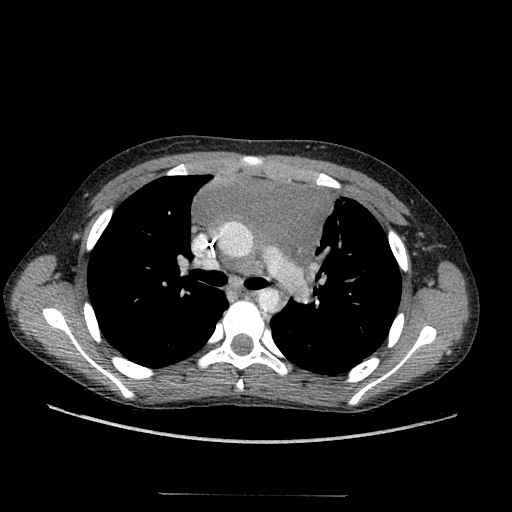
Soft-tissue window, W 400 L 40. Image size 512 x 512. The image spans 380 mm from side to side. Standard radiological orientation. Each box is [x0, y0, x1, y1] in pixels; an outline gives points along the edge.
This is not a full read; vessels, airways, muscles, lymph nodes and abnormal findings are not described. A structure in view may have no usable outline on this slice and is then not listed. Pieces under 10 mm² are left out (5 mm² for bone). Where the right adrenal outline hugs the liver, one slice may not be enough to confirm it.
Axial CT, boy aged 15, IV and oral contrast given.
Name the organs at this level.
Right lung, spinal canal, esophagus and left lung.
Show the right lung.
Outline 165,176 208,178 191,198 189,249 186,254 179,253 175,263 179,278 188,276 193,270 220,272 226,279 222,285 212,285 201,279 196,281 220,290 227,306 207,340 196,351 167,365 149,367 127,357 102,332 88,290 88,265 94,248 121,204 147,184 with a hole 182,286 190,294 181,298 179,289.
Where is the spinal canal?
At [231, 333, 253, 355].
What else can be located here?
Esophagus: [237, 287, 257, 299]
Left lung: outline 343,199 354,200 381,227 399,271 401,289 395,314 379,345 344,371 317,373 297,365 280,350 272,335 270,321 290,301 304,306 312,304 315,310 320,307 316,292 328,279 322,266 332,249 329,243 322,247 320,241 326,221 338,201 342,205 346,202 with a hole 338,233 342,235 342,247 339,250 337,248 with a hole 357,275 359,277 353,282 344,284 341,281
Skeleton: outline 46,308 54,308 63,316 71,334 84,353 102,369 115,377 124,387 130,391 132,395 125,396 111,379 93,366 82,355 70,337 62,329 54,327 47,322 43,315 43,311; outline 86,304 88,304 91,307 97,323 100,338 98,341 93,338 86,324 84,316 84,306; outline 107,210 111,211 109,220 94,244 89,249 87,247 87,240 90,231 98,218; outline 115,357 127,360 146,368 151,371 151,374 145,378 131,378 122,373 114,365 112,360; [168, 164, 186, 174]; outline 239,301 250,302 256,307 263,322 263,329 270,333 271,339 281,355 275,354 267,347 262,340 262,334 258,341 285,367 285,373 281,374 268,365 259,362 254,362 244,368 239,368 225,361 213,362 206,366 200,364 200,360 204,356 219,348 224,342 226,338 225,331 219,339 212,342 209,340 217,325 223,322 230,307 with a hole 238,333 245,333 252,338 253,349 247,355 236,355 230,348 232,338; [237, 380, 243, 388]; [244, 157, 260, 163]; [317, 174, 339, 187]; outline 372,358 375,358 378,361 375,368 364,378 357,381 349,381 350,372 356,366; outline 425,326 430,326 436,331 434,339 431,342 416,348 396,370 367,389 355,403 351,403 350,401 353,396 362,388 382,377 393,369 407,355 419,337 420,332; outline 400,314 403,315 403,325 401,332 396,342 393,345 389,346 388,341 390,329 394,320; outline 391,232 398,237 405,250 407,259 407,268 405,270 399,264 390,246 389,235
Outer skin contour: outline 171,136 328,142 363,152 393,168 425,197 452,229 473,275 479,315 473,341 465,356 431,385 372,411 355,414 233,405 176,411 137,409 108,401 43,364 21,345 12,331 4,303 4,287 9,277 99,166 129,148